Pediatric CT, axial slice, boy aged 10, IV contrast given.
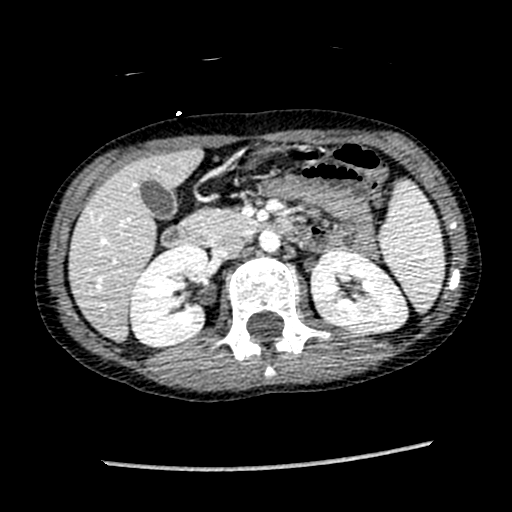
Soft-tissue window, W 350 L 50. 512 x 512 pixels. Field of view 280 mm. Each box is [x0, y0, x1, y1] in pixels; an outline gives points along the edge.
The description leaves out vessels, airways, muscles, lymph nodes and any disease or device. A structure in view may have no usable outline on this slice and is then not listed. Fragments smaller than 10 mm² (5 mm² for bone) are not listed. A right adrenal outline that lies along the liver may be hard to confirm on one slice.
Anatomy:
Spinal canal: outline 265,312 275,313 280,316 283,320 283,328 281,331 275,337 269,340 263,340 253,336 248,329 248,324 251,318 256,314
Liver: outline 192,148 201,148 203,156 176,187 171,188 152,176 143,176 136,184 137,196 154,223 155,238 150,257 129,296 126,336 120,343 112,341 86,319 72,293 68,253 78,216 93,193 127,165 162,153; about 35.2 cm² on this slice
Gallbladder: outline 146,178 152,178 162,182 173,192 176,201 176,212 171,218 156,218 151,214 142,201 138,192 138,187 139,184; about 3.5 cm² on this slice
Spleen: outline 400,178 411,179 423,192 436,215 442,237 444,278 436,298 424,314 414,308 377,244 377,234 385,220 392,187; about 18.4 cm² on this slice
Pancreas: outline 203,208 218,208 245,213 253,218 257,224 257,230 252,236 248,237 242,235 228,235 218,238 207,237 194,230 183,221 189,215; about 5.1 cm² on this slice
Duodenum: outline 174,225 183,225 203,236 207,241 203,245 193,243 181,243 172,246 163,245 161,242 162,233 167,228; about 2.1 cm² on this slice
Small intestine: outline 320,161 352,167 376,186 370,205 377,259 341,247 315,254 277,233 273,223 277,218 319,224 327,218 328,212 310,203 265,197 259,189 261,182 281,172; about 22.7 cm² on this slice
Large intestine: outline 340,143 356,143 365,145 377,151 386,163 386,174 383,176 371,176 356,167 336,162 316,153; about 4.2 cm² on this slice
Right kidney: outline 183,245 197,246 207,255 207,277 192,287 187,299 202,308 203,325 199,332 181,342 163,347 149,346 140,341 132,329 132,292 141,274 159,255; about 18.1 cm² on this slice
Left kidney: outline 337,249 363,256 391,279 408,308 402,326 360,335 339,328 320,315 310,289 311,274 324,253; about 18.6 cm² on this slice
Skeleton: outline 262,257 287,264 293,270 292,274 297,282 294,285 297,287 295,308 298,319 309,329 329,335 309,336 298,353 280,350 276,344 283,338 284,319 273,310 258,310 249,316 245,328 250,341 260,350 240,360 225,341 233,319 229,285 238,268; [449, 269, 459, 289]
Outer skin contour: outline 286,108 336,110 392,124 416,137 448,168 471,210 481,251 477,292 455,330 418,361 362,383 326,391 271,393 223,402 192,402 146,393 99,375 75,360 44,325 34,290 36,248 42,222 53,196 67,176 105,143 154,122 194,114